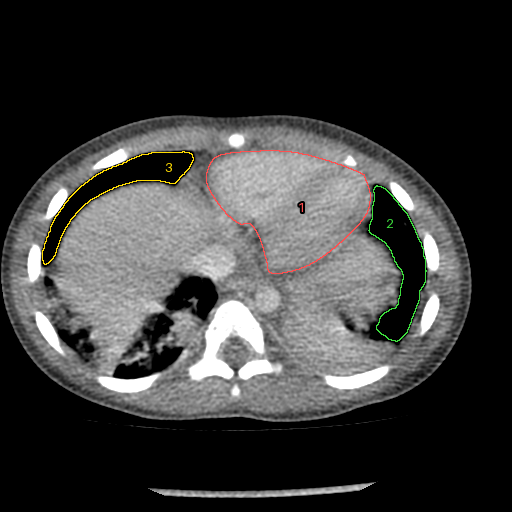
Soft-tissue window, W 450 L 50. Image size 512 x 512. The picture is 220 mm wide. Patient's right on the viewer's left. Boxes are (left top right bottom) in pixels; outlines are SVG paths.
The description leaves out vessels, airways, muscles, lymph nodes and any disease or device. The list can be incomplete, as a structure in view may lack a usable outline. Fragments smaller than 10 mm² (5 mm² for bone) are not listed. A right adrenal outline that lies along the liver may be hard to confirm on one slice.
Axial CT image, 3-year-old girl, with intravenous and oral contrast.
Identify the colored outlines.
1: heart
2: left lung
3: right lung
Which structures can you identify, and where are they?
The spinal canal is at (219 337 251 366). Right lung: outline M182 151L191 153L193 160L175 183L137 180L114 187L91 199L70 220L53 258L48 263H43L42 250L50 226L64 203L81 185L103 170L141 154Z. Left lung at outline M376 185L385 188L407 213L421 242L425 258V282L419 291L418 303L407 332L397 341L388 339L376 329L380 316L398 303L403 278L389 248L368 230L372 218L373 189Z. Heart: outline M260 150L298 152L341 164L364 174L369 188V207L360 223L329 252L299 269L269 272L254 228L228 216L206 183V172L214 157L230 152Z. Liver: outline M137 185L169 186L189 198L213 232L212 246L216 255L207 264L182 270L162 296L140 316L108 326L63 295L56 276L58 255L69 227L88 206L108 194Z; (310 242 384 288). Spleen at (339 282 398 321). The bones are at (27 244 41 281); (35 312 63 353); (44 188 67 219); (93 149 127 169); (98 374 158 392); outline M230 300L243 304L258 323L262 331L263 352H257L248 341L237 334L231 333L219 345L216 357L232 370V376L225 378L220 375H210L199 380L192 379L189 374V368L203 357L206 348L205 333L214 318L216 310Z; (228 134 243 147); (232 387 238 394); (238 359 280 379); outline M382 366L388 367L387 372L384 375L371 383L357 388L340 389L328 384L325 379V376L327 375L349 376L363 373Z; (346 158 353 164); (390 182 414 210); (421 294 439 333); (424 233 439 270). Skin surface: outline M274 114L314 118L365 136L411 166L448 207L467 251L471 289L461 331L440 365L422 382L391 399L326 419L283 423L246 419L159 421L140 418L84 399L45 374L20 343L1 304L0 272L1 236L40 176L85 142L139 120L171 115Z.